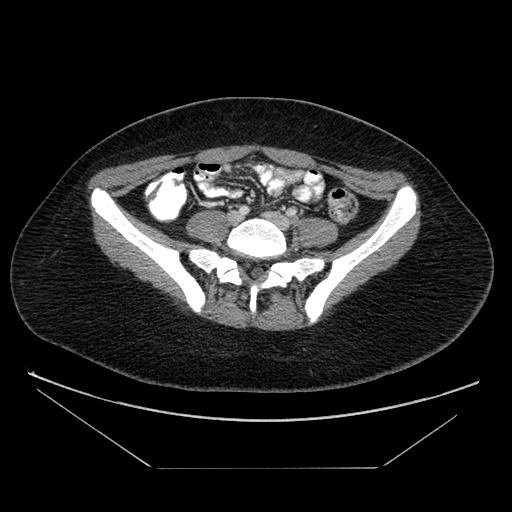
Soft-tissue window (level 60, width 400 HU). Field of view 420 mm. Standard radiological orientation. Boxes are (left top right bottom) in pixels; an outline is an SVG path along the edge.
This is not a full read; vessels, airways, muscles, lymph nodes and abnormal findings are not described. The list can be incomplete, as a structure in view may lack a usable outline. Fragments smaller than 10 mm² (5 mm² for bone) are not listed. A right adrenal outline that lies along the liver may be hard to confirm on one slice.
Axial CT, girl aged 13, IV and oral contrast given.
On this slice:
[{"structure": "large intestine", "location": ["(144 166 187 222)", "(328 187 358 224)"]},
{"structure": "small intestine", "location": ["outline M196 162L230 163L232 165L231 170H220L215 176L214 182L221 187H231L240 189L243 192L242 195L238 198H230L225 195L209 198L204 195L196 185L193 177V171Z", "outline M252 161L268 162L290 169L319 170L323 175L325 183L324 190L319 199L313 204L304 203L296 199L292 194L293 184L285 187L280 196L273 197L268 193L256 173L249 166V163Z"]},
{"structure": "skeleton", "location": ["outline M97 188L110 197L135 228L156 243L178 253V259L183 268L203 292L204 302L199 311H195L191 307L183 290L167 272L146 253L126 239L95 210L91 197Z", "outline M196 249H205L212 251L220 258L225 257L233 260L237 265L236 268L239 273L238 276L241 282L238 284H235L230 281L222 282L218 277L216 267L212 268L208 272L198 266L190 258L191 250Z", "(228 219 285 257)", "(250 286 257 311)", "outline M303 258L320 259L323 261V266L319 270L309 273L301 280L298 279L295 275H292L290 280L286 282L284 287L280 285H273L270 287L262 286L267 279L268 274L271 271L270 268L272 265L280 262L293 263Z", "outline M406 186L411 188L415 194L414 214L383 244L357 263L343 277L329 293L320 314L314 321H311L305 309L306 301L316 286L329 275L332 269V262L359 247L374 234L389 213L398 192Z"]},
{"structure": "outer skin contour", "location": ["outline M226 96L291 98L344 112L403 140L435 166L483 227L493 255V277L487 298L471 323L453 342L406 370L346 389L315 393L187 391L147 385L113 373L44 341L26 326L18 313L10 286L12 254L26 222L67 169L95 144L133 122L191 102Z"]}]